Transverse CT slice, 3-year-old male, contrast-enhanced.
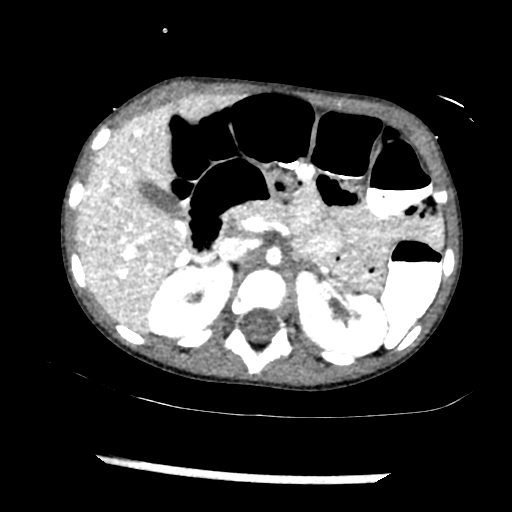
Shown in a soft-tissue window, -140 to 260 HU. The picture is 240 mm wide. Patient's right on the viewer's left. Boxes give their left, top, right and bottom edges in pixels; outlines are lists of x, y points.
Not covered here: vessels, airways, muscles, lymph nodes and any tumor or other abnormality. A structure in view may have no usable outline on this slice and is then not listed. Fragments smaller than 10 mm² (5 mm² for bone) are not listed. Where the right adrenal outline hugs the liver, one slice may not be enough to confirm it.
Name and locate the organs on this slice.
Liver: outline (220, 92) (245, 95) (195, 119) (178, 110) (170, 111) (165, 126) (171, 176) (166, 186) (142, 176) (132, 186) (138, 196) (159, 212) (176, 218) (171, 221) (183, 238) (179, 256) (149, 300) (145, 316) (148, 333) (142, 335) (118, 322) (105, 310) (84, 274) (75, 237) (76, 215) (84, 186) (94, 161) (117, 130) (169, 100); area 36.2 cm²
Gallbladder: outline (140, 179) (150, 180) (169, 192) (183, 206) (183, 214) (181, 216) (172, 216) (166, 214) (139, 194) (135, 188) (135, 184); area 2.2 cm²
Right kidney: outline (218, 262) (226, 262) (231, 266) (232, 281) (227, 299) (217, 317) (201, 331) (186, 337) (169, 338) (149, 331) (147, 317) (150, 302) (166, 279) (185, 266) (200, 267); area 10.5 cm²
Large bowel: outline (272, 90) (301, 96) (329, 110) (367, 113) (388, 121) (414, 148) (424, 170) (433, 180) (433, 191) (401, 211) (381, 218) (368, 204) (367, 184) (363, 179) (341, 179) (319, 172) (301, 177) (284, 167) (263, 165) (247, 155) (237, 154) (211, 163) (195, 181) (184, 204) (168, 189) (173, 175) (168, 151) (169, 113) (176, 111) (196, 120) (246, 95); left=173, top=245, right=190, bottom=270; left=175, top=218, right=185, bottom=236; outline (403, 239) (422, 241) (443, 254) (440, 285) (425, 313) (393, 348) (388, 349) (384, 343) (390, 332) (390, 321) (380, 295) (388, 276) (390, 252) (396, 243); area 50.8 cm²
Duodenum: outline (236, 156) (245, 156) (266, 170) (274, 199) (252, 201) (232, 209) (227, 216) (216, 256) (206, 264) (196, 264) (191, 260) (188, 248) (186, 206) (195, 184) (204, 172) (214, 163); area 11.6 cm²
Pancreas: outline (276, 199) (280, 200) (283, 203) (286, 210) (285, 216) (282, 219) (265, 219) (249, 215) (243, 217) (239, 221) (239, 224) (243, 229) (244, 233) (234, 236) (227, 236) (225, 234) (228, 218) (233, 210) (246, 204) (255, 202) (272, 202); area 2.4 cm²
Vertebral canal: left=239, top=307, right=280, bottom=343
Stomach: left=269, top=169, right=294, bottom=196; area 1.3 cm²
Small bowel: outline (317, 174) (341, 181) (362, 181) (367, 206) (382, 220) (433, 195) (443, 212) (444, 248) (441, 250) (418, 237) (400, 237) (387, 254) (386, 277) (379, 294) (352, 291) (339, 282) (327, 267) (304, 256) (292, 243) (284, 223) (287, 215) (284, 201) (296, 191) (294, 177) (309, 179); area 23.8 cm²
Left kidney: outline (303, 270) (308, 270) (315, 276) (323, 291) (327, 308) (337, 320) (351, 322) (357, 317) (343, 295) (369, 294) (374, 297) (381, 304) (388, 322) (388, 332) (381, 346) (368, 354) (354, 357) (314, 344) (303, 331) (296, 302) (295, 281) (298, 273); area 10.4 cm²
Bone: left=69, top=182, right=83, bottom=207; left=71, top=254, right=86, bottom=286; left=91, top=128, right=110, bottom=150; left=116, top=325, right=144, bottom=344; left=178, top=329, right=211, bottom=346; outline (283, 327) (286, 330) (287, 341) (291, 347) (290, 351) (287, 355) (281, 355) (268, 362) (259, 372) (250, 373) (242, 358) (225, 346) (225, 341) (237, 328) (242, 333) (250, 348) (256, 354) (259, 354) (270, 345) (272, 338); left=232, top=269, right=286, bottom=314; left=321, top=350, right=353, bottom=365; left=397, top=326, right=420, bottom=350; left=433, top=191, right=447, bottom=202; left=442, top=249, right=454, bottom=276
Body surface (skin): outline (183, 76) (232, 78) (271, 88) (370, 96) (407, 110) (429, 129) (443, 154) (459, 203) (461, 264) (455, 289) (441, 320) (411, 356) (380, 375) (336, 389) (296, 391) (218, 383) (184, 377) (150, 365) (118, 347) (92, 323) (71, 289) (62, 257) (60, 221) (68, 179) (88, 136) (108, 114) (154, 84)